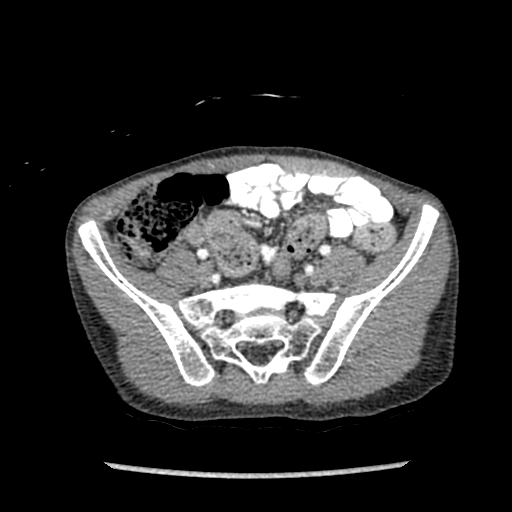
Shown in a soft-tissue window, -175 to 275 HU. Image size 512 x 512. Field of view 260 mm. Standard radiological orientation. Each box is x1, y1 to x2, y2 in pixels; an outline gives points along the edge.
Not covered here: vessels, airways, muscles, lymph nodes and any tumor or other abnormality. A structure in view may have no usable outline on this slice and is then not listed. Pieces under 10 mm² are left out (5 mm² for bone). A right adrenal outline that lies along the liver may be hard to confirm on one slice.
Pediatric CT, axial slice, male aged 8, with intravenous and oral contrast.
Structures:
Large bowel at outline [182, 172, 222, 173, 226, 176, 228, 203, 250, 226, 256, 244, 257, 262, 250, 272, 232, 275, 224, 271, 202, 240, 177, 247, 146, 268, 131, 264, 120, 254, 114, 242, 114, 225, 122, 209, 155, 180]; outline [313, 210, 317, 211, 324, 220, 323, 234, 315, 246, 306, 255, 297, 259, 291, 265, 288, 275, 284, 278, 281, 277, 275, 272, 275, 266, 290, 229, 298, 218]; x1=350 y1=223 x2=395 y2=251; area 32.9 cm². The small bowel is at outline [263, 162, 321, 178, 358, 176, 387, 199, 392, 217, 358, 223, 340, 238, 332, 236, 328, 212, 338, 203, 324, 195, 307, 193, 287, 212, 272, 219, 235, 204, 231, 200, 231, 174]; x1=260 y1=243 x2=276 y2=264; area 16.9 cm². Bone at outline [90, 220, 95, 223, 105, 249, 121, 275, 137, 290, 172, 308, 213, 370, 213, 376, 208, 382, 193, 385, 185, 380, 169, 346, 150, 317, 104, 273, 85, 248, 78, 229]; outline [252, 284, 272, 286, 296, 295, 303, 292, 335, 295, 322, 315, 309, 314, 304, 303, 296, 297, 283, 305, 281, 316, 286, 322, 292, 324, 307, 317, 319, 331, 302, 359, 291, 360, 282, 372, 272, 372, 264, 383, 257, 383, 237, 363, 214, 358, 202, 336, 209, 325, 206, 323, 198, 327, 191, 323, 179, 307, 179, 302, 185, 298] with a hole [223, 308, 233, 309, 244, 316, 226, 331, 211, 325, 214, 313] with a hole [242, 339, 257, 344, 280, 339, 285, 346, 266, 366, 258, 367, 235, 349, 235, 344]; outline [425, 204, 436, 210, 438, 216, 421, 255, 400, 282, 367, 315, 333, 374, 320, 383, 309, 382, 304, 374, 330, 329, 337, 310, 346, 298, 375, 288, 393, 271, 414, 237]. Body surface (skin): outline [243, 145, 297, 146, 327, 152, 419, 186, 443, 204, 457, 239, 460, 280, 453, 362, 445, 379, 433, 390, 411, 403, 382, 413, 328, 421, 282, 418, 181, 421, 144, 413, 120, 397, 92, 351, 74, 306, 65, 259, 65, 237, 70, 218, 88, 196, 130, 175, 200, 152].